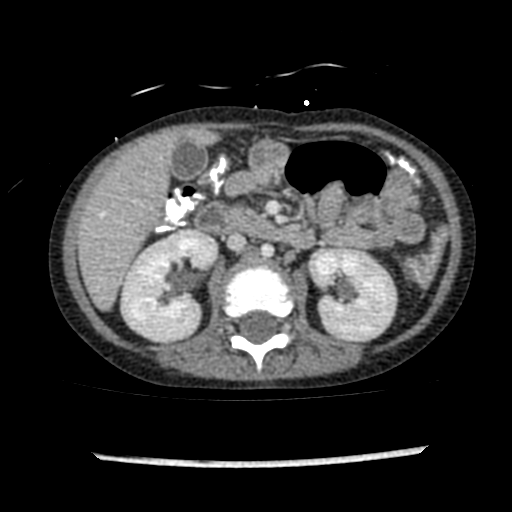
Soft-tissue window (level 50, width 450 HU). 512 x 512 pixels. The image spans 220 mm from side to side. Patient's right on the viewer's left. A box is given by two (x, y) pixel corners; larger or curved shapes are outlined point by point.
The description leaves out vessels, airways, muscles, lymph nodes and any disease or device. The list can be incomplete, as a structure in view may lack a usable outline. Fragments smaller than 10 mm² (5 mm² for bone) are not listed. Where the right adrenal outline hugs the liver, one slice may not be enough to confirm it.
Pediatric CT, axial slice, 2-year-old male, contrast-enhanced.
On this slice:
Spinal canal: (241, 312)-(275, 342). Liver: outline (187, 128) (214, 130) (222, 138) (206, 145) (189, 138) (177, 142) (172, 148) (167, 161) (169, 183) (159, 216) (127, 266) (113, 305) (108, 311) (100, 310) (86, 289) (78, 260) (79, 223) (86, 202) (106, 171) (124, 152) (157, 134). Gallbladder: (169, 140)-(207, 180). The pancreas is at (229, 200)-(256, 222). Duodenum at outline (214, 200) (221, 200) (227, 206) (228, 217) (239, 223) (251, 222) (260, 216) (272, 220) (276, 226) (285, 226) (296, 222) (302, 231) (311, 228) (315, 235) (315, 243) (310, 248) (304, 249) (296, 247) (288, 241) (269, 240) (250, 235) (235, 227) (227, 235) (212, 234) (196, 227) (193, 221) (196, 213) (203, 205). Small intestine: outline (268, 137) (287, 147) (281, 165) (271, 172) (266, 185) (257, 184) (254, 188) (242, 195) (232, 198) (227, 197) (225, 194) (225, 183) (229, 175) (237, 171) (247, 170) (250, 166) (248, 148) (257, 141); outline (395, 168) (401, 168) (406, 173) (411, 184) (411, 194) (420, 197) (420, 207) (416, 213) (425, 222) (423, 238) (417, 243) (394, 239) (391, 246) (381, 244) (372, 247) (326, 242) (321, 236) (318, 218) (322, 191) (338, 182) (349, 204) (361, 205) (371, 199) (371, 214) (379, 220) (383, 214) (384, 188) (390, 171). Large intestine at outline (221, 152) (229, 156) (230, 165) (220, 195) (203, 203) (194, 213) (190, 225) (175, 228) (166, 233) (156, 233) (154, 229) (159, 221) (169, 189) (186, 182) (196, 182); outline (327, 138) (355, 141) (404, 154) (416, 166) (423, 181) (421, 188) (413, 186) (402, 167) (391, 168) (383, 187) (381, 216) (376, 218) (371, 197) (361, 203) (352, 203) (348, 201) (342, 184) (334, 181) (319, 192) (316, 216) (310, 219) (306, 197) (285, 180) (283, 166) (294, 144); outline (442, 222) (447, 223) (448, 239) (431, 285) (427, 291) (424, 291) (404, 275) (400, 267) (399, 260) (402, 256) (424, 250) (429, 244) (429, 237) (432, 228). Right kidney: outline (185, 228) (204, 232) (216, 241) (216, 260) (207, 271) (193, 268) (187, 256) (174, 260) (163, 282) (160, 299) (167, 305) (174, 300) (192, 298) (199, 305) (202, 316) (197, 329) (188, 337) (172, 343) (155, 342) (131, 330) (122, 317) (119, 299) (124, 276) (145, 247). Left kidney: outline (323, 247) (369, 252) (390, 273) (397, 289) (398, 305) (388, 328) (375, 339) (364, 343) (345, 341) (332, 336) (322, 326) (317, 303) (323, 294) (332, 295) (340, 301) (349, 301) (355, 296) (352, 284) (340, 275) (325, 292) (312, 281) (306, 263) (311, 253). Bones at (225, 269)-(292, 316); outline (281, 333) (284, 333) (288, 337) (288, 341) (281, 348) (275, 347) (268, 350) (263, 355) (261, 360) (261, 366) (259, 369) (254, 358) (250, 353) (243, 349) (232, 347) (231, 338) (235, 335) (241, 336) (249, 342) (258, 345) (262, 344) (273, 336). The skin surface is at outline (209, 105) (279, 110) (358, 110) (409, 132) (449, 164) (463, 184) (471, 204) (475, 255) (465, 296) (451, 320) (432, 341) (396, 367) (347, 385) (310, 390) (230, 391) (173, 388) (140, 380) (111, 364) (74, 331) (56, 302) (48, 261) (52, 223) (66, 189) (88, 161) (124, 134) (162, 116).